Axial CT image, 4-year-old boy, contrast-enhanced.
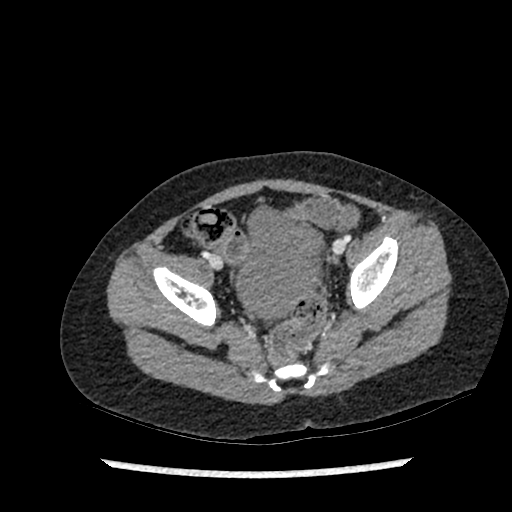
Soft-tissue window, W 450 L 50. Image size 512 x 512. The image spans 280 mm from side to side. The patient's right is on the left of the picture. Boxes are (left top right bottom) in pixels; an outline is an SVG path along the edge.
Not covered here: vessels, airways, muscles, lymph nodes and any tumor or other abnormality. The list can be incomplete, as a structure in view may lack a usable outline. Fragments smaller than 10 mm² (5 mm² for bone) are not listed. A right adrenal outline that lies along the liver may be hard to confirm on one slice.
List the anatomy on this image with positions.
Small intestine: outline M208 205L227 210L240 223L249 242L250 250L244 261L237 266L228 265L219 254L203 248L193 238L183 235L180 231L179 223L184 215Z. The large intestine is at (284 197 360 232); (290 293 327 341). Urinary bladder at outline M260 204H267L309 224L325 239L319 286L298 299L283 317L276 319L253 315L240 302L236 291L237 274L251 252L247 221Z. The rectum is at (267 319 312 369). Skeleton at outline M157 267H165L182 279L199 286L210 293L216 308V316L211 325H204L197 322L176 307L160 291L153 274V271Z; (255 374 264 381); (269 380 280 391); (275 364 306 378); (304 375 315 388); (317 365 327 374); outline M387 236L394 239L397 243V259L392 274L388 282L374 299L364 307L357 308L351 298L349 287L351 274L355 267L378 247Z. The outer skin contour is at outline M286 151L327 152L384 170L438 199L480 237L507 282L509 298L493 349L477 381L452 397L375 421L251 439H209L171 433L114 415L88 400L75 386L64 365L60 328L70 289L103 236L152 189L188 168L224 158Z.